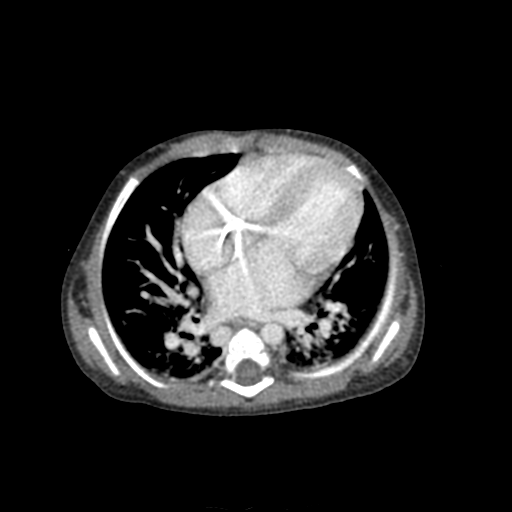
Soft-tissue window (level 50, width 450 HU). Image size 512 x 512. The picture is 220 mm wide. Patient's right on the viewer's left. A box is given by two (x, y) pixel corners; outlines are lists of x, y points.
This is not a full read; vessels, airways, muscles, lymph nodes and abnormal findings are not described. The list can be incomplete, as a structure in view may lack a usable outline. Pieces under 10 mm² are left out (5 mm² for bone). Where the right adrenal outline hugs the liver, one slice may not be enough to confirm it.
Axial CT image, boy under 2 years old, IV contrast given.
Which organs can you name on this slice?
Spinal canal, right lung, left lung, heart and esophagus.
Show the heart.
Outline (286, 153) (322, 158) (357, 183) (362, 196) (362, 210) (351, 243) (329, 276) (300, 305) (259, 310) (214, 305) (206, 278) (196, 273) (184, 253) (184, 214) (208, 185) (221, 180) (238, 165).
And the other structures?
- Spinal canal: (237, 360)-(259, 385)
- Right lung: outline (215, 154) (233, 154) (237, 161) (228, 172) (204, 186) (174, 220) (173, 264) (165, 258) (161, 244) (149, 237) (163, 265) (177, 281) (171, 286) (149, 273) (148, 276) (164, 294) (152, 296) (143, 291) (141, 295) (162, 306) (179, 306) (182, 309) (163, 333) (164, 347) (170, 352) (179, 352) (195, 364) (202, 359) (204, 349) (220, 350) (199, 371) (178, 376) (168, 369) (158, 370) (142, 365) (117, 332) (104, 300) (104, 254) (120, 212) (146, 177) (173, 161); (185, 270)-(195, 281)
- Left lung: outline (365, 192) (372, 198) (385, 232) (388, 248) (387, 276) (381, 299) (365, 331) (351, 349) (343, 355) (333, 357) (323, 354) (324, 346) (335, 328) (340, 327) (349, 314) (342, 303) (334, 301) (329, 295) (340, 276) (340, 263) (354, 243) (364, 212)
- Esophagus: (233, 317)-(246, 324)
- Skeleton: outline (90, 328) (93, 328) (96, 331) (109, 358) (118, 371) (116, 374) (111, 370) (104, 357) (91, 340) (88, 333) (88, 330); outline (131, 178) (135, 179) (137, 183) (121, 206) (102, 243) (110, 213) (121, 192); outline (106, 319) (117, 340) (127, 355) (145, 374) (156, 382) (162, 384) (162, 386) (155, 385) (142, 377) (127, 362) (114, 343); (221, 377)-(273, 396); outline (244, 328) (253, 332) (261, 340) (263, 344) (262, 351) (266, 354) (268, 362) (262, 366) (250, 357) (245, 357) (242, 358) (235, 365) (232, 371) (229, 371) (226, 367) (228, 342) (240, 330); outline (392, 278) (393, 288) (388, 311) (377, 332) (363, 348) (359, 355) (355, 357) (347, 365) (333, 373) (319, 376) (304, 375) (313, 374) (326, 368) (338, 366) (359, 350) (378, 321) (388, 295); (349, 166)-(360, 177); outline (395, 321) (399, 325) (397, 332) (383, 350) (381, 355) (374, 361) (373, 358) (375, 353) (390, 326)
- Outer skin contour: outline (264, 128) (308, 131) (346, 144) (374, 167) (393, 193) (411, 232) (423, 287) (424, 327) (413, 364) (394, 383) (373, 393) (320, 407) (265, 415) (183, 413) (109, 395) (77, 364) (68, 346) (61, 317) (61, 292) (66, 270) (100, 200) (126, 165) (162, 142) (199, 131)